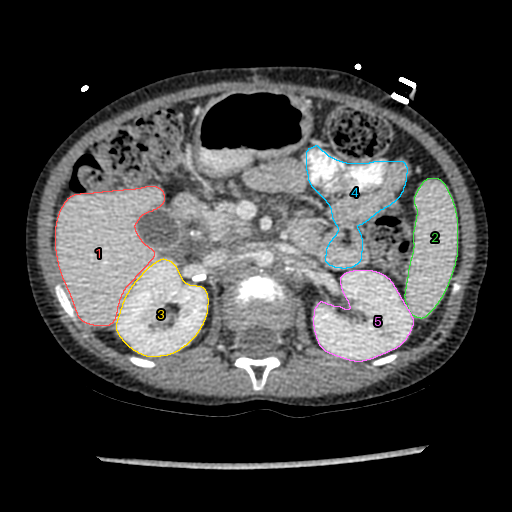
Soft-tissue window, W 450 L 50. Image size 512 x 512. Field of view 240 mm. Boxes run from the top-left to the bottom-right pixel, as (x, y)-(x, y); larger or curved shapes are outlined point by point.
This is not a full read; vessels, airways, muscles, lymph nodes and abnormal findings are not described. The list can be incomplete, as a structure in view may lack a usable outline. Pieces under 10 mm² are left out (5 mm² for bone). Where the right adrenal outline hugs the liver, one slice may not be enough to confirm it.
Axial CT image, female, 5 years old, IV and oral contrast given.
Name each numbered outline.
1: liver
2: spleen
3: right kidney
4: small intestine
5: left kidney
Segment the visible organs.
| Label | Position |
|---|---|
| Liver | outline (145, 186) (156, 186) (164, 194) (163, 203) (143, 214) (134, 226) (141, 240) (154, 251) (154, 256) (123, 291) (112, 323) (86, 323) (77, 315) (58, 266) (55, 226) (59, 211) (67, 198) (74, 194) |
| Large intestine | outline (169, 107) (180, 112) (183, 127) (182, 158) (176, 168) (146, 183) (129, 187) (91, 191) (70, 191) (67, 188) (70, 173) (86, 147) (121, 122); outline (342, 104) (352, 105) (381, 116) (391, 129) (393, 140) (390, 146) (366, 161) (352, 163) (342, 159) (331, 147) (325, 135) (325, 123) (328, 114) (333, 108); (368, 209)-(411, 279) |
| Right kidney | outline (163, 258) (176, 266) (186, 283) (205, 289) (207, 313) (196, 335) (179, 350) (167, 355) (146, 356) (122, 340) (116, 330) (116, 322) (131, 286) (149, 266) |
| Gallbladder | (136, 211)-(179, 249) |
| Duodenum | (168, 192)-(209, 219); (289, 217)-(331, 253) |
| Stomach | outline (246, 90) (298, 93) (310, 111) (306, 138) (289, 153) (243, 171) (224, 176) (199, 175) (194, 167) (192, 140) (202, 110) (213, 98) |
| Spinal canal | (242, 328)-(271, 357) |
| Pancreas | (244, 159)-(306, 194) |
| Small intestine | outline (315, 145) (329, 156) (347, 163) (403, 161) (407, 167) (400, 196) (357, 226) (362, 238) (362, 251) (360, 261) (352, 267) (334, 267) (325, 261) (326, 248) (338, 228) (329, 205) (308, 180) (306, 151) |
| Left kidney | outline (353, 270) (372, 270) (389, 278) (413, 318) (411, 330) (399, 346) (362, 361) (349, 360) (325, 351) (318, 343) (313, 325) (314, 309) (320, 301) (345, 309) (350, 307) (342, 291) (340, 277) |
| Spleen | outline (427, 178) (440, 179) (452, 198) (457, 217) (457, 256) (442, 297) (425, 317) (420, 318) (410, 313) (404, 294) (414, 246) (413, 231) (417, 214) (414, 196) |
| Skeleton | (56, 285)-(73, 315); (131, 357)-(154, 367); outline (240, 357) (246, 357) (251, 359) (264, 359) (268, 357) (275, 357) (279, 361) (279, 364) (268, 372) (262, 387) (260, 389) (254, 389) (251, 378) (247, 371) (243, 368) (238, 367) (235, 364) (236, 360); (238, 276)-(281, 301); (374, 354)-(396, 365); (391, 93)-(406, 103) |
| Outer skin contour | outline (266, 66) (340, 70) (396, 93) (429, 121) (462, 157) (479, 189) (488, 234) (485, 272) (466, 335) (452, 356) (421, 381) (387, 395) (341, 405) (296, 407) (266, 402) (187, 405) (146, 397) (99, 378) (76, 362) (58, 343) (32, 293) (26, 260) (26, 222) (38, 177) (74, 130) (100, 109) (134, 90) (187, 72) |